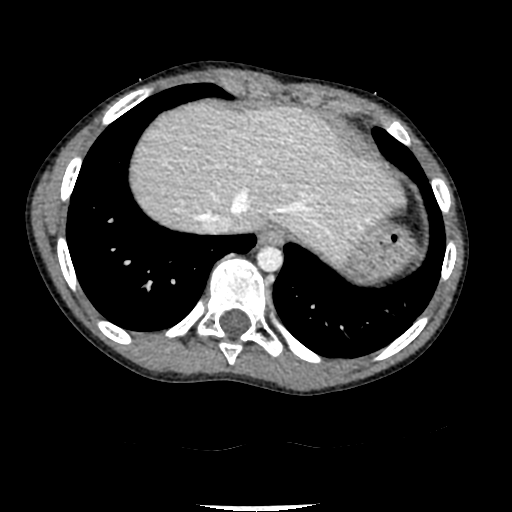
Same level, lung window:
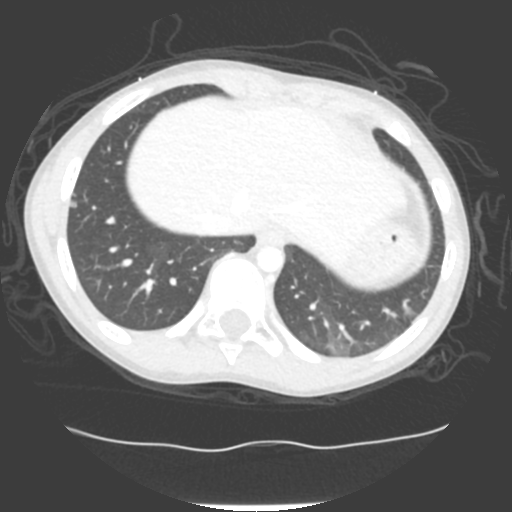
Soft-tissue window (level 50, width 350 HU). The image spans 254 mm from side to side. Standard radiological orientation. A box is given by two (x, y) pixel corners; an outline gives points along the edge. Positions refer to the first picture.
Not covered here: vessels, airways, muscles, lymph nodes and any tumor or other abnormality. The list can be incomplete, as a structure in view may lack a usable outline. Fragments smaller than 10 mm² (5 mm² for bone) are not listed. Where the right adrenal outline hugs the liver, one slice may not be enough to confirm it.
Axial CT image, 8 y, female, contrast-enhanced.
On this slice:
Right lung: outline (187, 84) (211, 84) (225, 95) (196, 97) (155, 114) (141, 130) (127, 160) (125, 182) (129, 195) (150, 222) (170, 232) (194, 236) (250, 234) (254, 236) (255, 243) (243, 253) (232, 249) (211, 264) (195, 304) (176, 323) (160, 329) (129, 329) (102, 314) (80, 284) (66, 236) (68, 209) (75, 205) (71, 198) (78, 175) (98, 137) (147, 98) with a hole (147, 279) (154, 281) (148, 294) (139, 288). The liver is at outline (203, 101) (242, 111) (290, 105) (314, 112) (341, 136) (359, 159) (381, 162) (393, 173) (403, 186) (406, 209) (379, 222) (354, 252) (344, 270) (275, 221) (267, 221) (245, 231) (219, 234) (186, 232) (164, 225) (147, 214) (132, 194) (129, 181) (132, 157) (145, 130) (161, 114). Spinal canal at outline (232, 308) (240, 309) (246, 312) (250, 320) (249, 327) (245, 332) (238, 336) (232, 336) (227, 334) (222, 329) (219, 322) (220, 314) (224, 310). The esophagus is at outline (265, 226) (278, 226) (286, 231) (286, 237) (282, 245) (269, 245) (263, 243) (259, 239) (260, 231). Left lung at outline (376, 129) (384, 130) (402, 144) (413, 155) (427, 179) (441, 215) (445, 237) (439, 277) (422, 311) (390, 341) (354, 357) (323, 355) (292, 334) (274, 304) (274, 283) (284, 265) (284, 247) (287, 244) (302, 248) (346, 284) (361, 290) (381, 290) (409, 278) (424, 265) (430, 250) (430, 214) (422, 190) (402, 167) (381, 151) (373, 135). Stomach at outline (387, 220) (406, 225) (419, 242) (419, 252) (395, 276) (375, 284) (360, 284) (351, 277) (347, 267) (370, 235). Bones: outline (61, 238) (64, 240) (67, 246) (69, 257) (75, 274) (75, 286) (73, 289) (66, 281) (58, 259) (57, 246) (58, 241); outline (74, 158) (78, 158) (80, 160) (79, 170) (71, 192) (65, 199) (62, 199) (61, 183) (63, 176) (68, 164); outline (100, 322) (109, 322) (122, 329) (129, 336) (129, 343) (122, 344) (109, 338) (99, 328) (98, 324); outline (138, 90) (148, 91) (146, 96) (139, 102) (112, 121) (104, 123) (103, 118) (106, 112) (114, 104) (125, 96); outline (199, 302) (201, 302) (203, 306) (203, 312) (200, 316) (184, 333) (172, 337) (168, 336) (166, 333) (171, 328) (182, 321); outline (234, 259) (250, 263) (263, 280) (265, 299) (263, 318) (281, 344) (281, 351) (275, 356) (256, 341) (241, 339) (252, 323) (247, 313) (238, 307) (226, 309) (220, 314) (218, 322) (224, 333) (222, 336) (204, 335) (198, 331) (201, 321) (208, 312) (210, 286) (216, 269) (222, 262); (220, 342)-(241, 364); outline (278, 324) (283, 327) (302, 345) (314, 353) (319, 358) (319, 361) (310, 362) (296, 355) (290, 348) (290, 345) (278, 327); outline (423, 318) (426, 319) (425, 325) (421, 331) (407, 345) (386, 358) (376, 359) (396, 339) (417, 321); (388, 122)-(409, 143); outline (436, 179) (441, 180) (448, 189) (450, 196) (450, 204) (447, 211) (442, 210) (434, 194) (432, 188) (432, 181); (442, 243)-(456, 279). Skin surface at outline (200, 61) (250, 64) (371, 92) (399, 109) (439, 157) (461, 203) (467, 230) (467, 264) (461, 290) (448, 320) (433, 342) (413, 361) (374, 381) (313, 395) (282, 393) (232, 381) (159, 381) (140, 375) (107, 356) (84, 337) (60, 309) (40, 275) (26, 231) (26, 202) (36, 173) (66, 133) (106, 99) (162, 71).